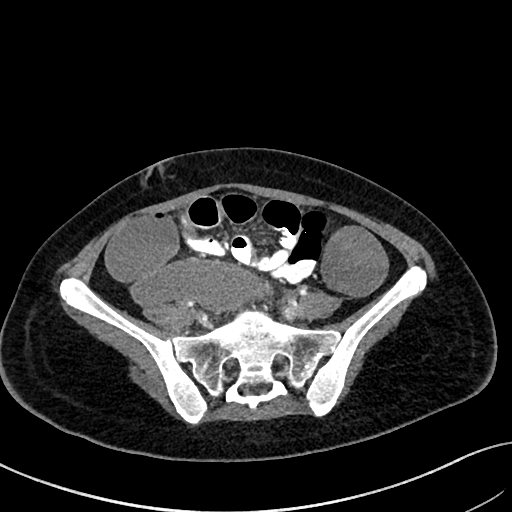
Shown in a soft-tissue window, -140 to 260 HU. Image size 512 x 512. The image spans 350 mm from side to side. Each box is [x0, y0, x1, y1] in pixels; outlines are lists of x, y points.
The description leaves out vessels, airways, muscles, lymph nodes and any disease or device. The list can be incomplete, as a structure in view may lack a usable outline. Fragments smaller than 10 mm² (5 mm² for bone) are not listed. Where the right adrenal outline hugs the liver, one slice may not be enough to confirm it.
Pediatric CT, axial slice, 15-year-old female, with contrast.
On this slice:
[{"structure": "large intestine", "location": ["outline 161,211 173,218 179,242 167,264 183,258 228,262 269,281 274,293 236,309 217,313 190,299 172,300 146,308 136,303 127,287 106,269 106,246 125,219", "outline 345,225 358,225 371,233 379,241 388,257 389,268 384,280 365,296 350,295 331,289 322,278 321,261 326,242 335,231"], "area": "61.7 cm²"},
{"structure": "small intestine", "location": ["outline 228,192 249,194 261,206 271,198 284,199 294,203 302,212 320,209 328,214 319,259 305,281 289,284 283,278 273,277 229,253 212,255 193,249 184,242 179,227 180,211 200,196 219,198"], "area": "43.9 cm²"},
{"structure": "bones", "location": ["outline 414,266 425,273 424,287 399,301 362,336 335,403 322,415 317,415 311,408 307,393 318,371 331,358 330,354 321,356 311,375 302,385 296,386 290,381 290,358 277,352 269,366 270,374 286,392 250,407 247,403 226,400 226,392 241,372 236,357 228,356 220,362 218,380 221,390 213,395 194,375 192,362 178,359 172,343 178,365 205,402 202,416 195,423 187,421 176,410 162,373 145,345 121,328 70,305 60,293 64,280 79,280 116,313 164,341 175,337 203,336 231,323 244,312 259,312 274,322 303,330 332,330 338,332 341,339 346,330 with a hole 255,375 271,381 272,389 265,395 240,396 237,387 246,380 246,376"]},
{"structure": "skin surface", "location": ["outline 247,147 293,152 340,166 382,186 424,214 470,269 491,312 497,356 486,385 456,405 383,435 327,451 263,461 171,461 126,453 62,431 24,408 1,384 0,328 22,276 42,244 100,194 147,166 190,152"]}]